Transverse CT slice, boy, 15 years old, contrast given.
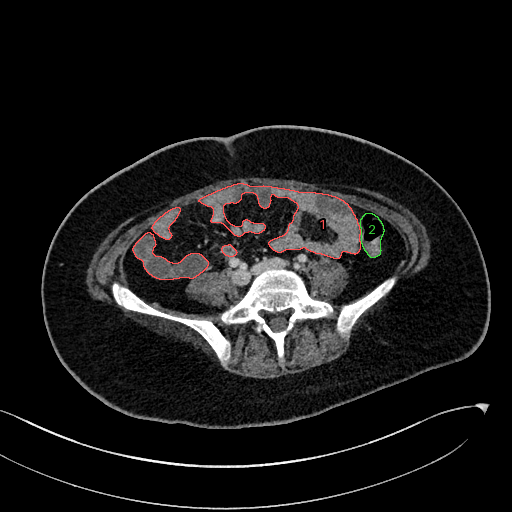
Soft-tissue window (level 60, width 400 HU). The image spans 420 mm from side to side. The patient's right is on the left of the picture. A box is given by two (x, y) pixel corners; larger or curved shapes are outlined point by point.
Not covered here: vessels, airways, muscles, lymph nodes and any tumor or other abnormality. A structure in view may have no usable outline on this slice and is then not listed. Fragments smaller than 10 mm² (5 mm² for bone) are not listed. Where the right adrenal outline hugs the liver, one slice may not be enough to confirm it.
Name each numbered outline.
1: small intestine
2: large intestine
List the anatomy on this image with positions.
- Small intestine: outline (147, 232) (153, 234) (156, 244) (152, 252) (156, 256) (161, 256) (170, 262) (177, 263) (190, 253) (199, 253) (208, 261) (207, 267) (193, 278) (180, 277) (173, 279) (159, 279) (152, 276) (146, 271) (143, 266) (143, 262) (135, 256) (132, 250) (135, 243); outline (175, 207) (179, 207) (180, 211) (175, 220) (168, 228) (172, 235) (171, 237) (169, 239) (165, 239) (155, 233) (151, 227) (160, 216) (168, 210); outline (237, 183) (322, 193) (343, 200) (351, 208) (359, 225) (359, 251) (355, 254) (343, 251) (339, 258) (333, 258) (304, 247) (281, 252) (273, 250) (268, 242) (287, 231) (298, 207) (289, 198) (273, 194) (266, 208) (259, 205) (257, 196) (252, 192) (245, 192) (238, 202) (223, 206) (226, 219) (235, 226) (240, 226) (245, 219) (265, 225) (259, 233) (249, 231) (240, 236) (234, 235) (222, 223) (211, 222) (213, 209) (198, 200); (221, 244)-(237, 256)
- Large intestine: (359, 213)-(384, 257)
- Skeleton: outline (115, 284) (120, 288) (128, 290) (145, 304) (164, 314) (190, 320) (205, 320) (211, 322) (229, 344) (225, 348) (221, 358) (218, 356) (208, 341) (191, 326) (181, 321) (163, 316) (128, 309) (122, 304) (118, 303) (113, 292) (113, 286); outline (268, 270) (292, 272) (301, 280) (307, 294) (313, 300) (324, 302) (331, 307) (331, 311) (329, 310) (325, 315) (319, 317) (297, 318) (289, 329) (290, 317) (295, 311) (292, 307) (275, 311) (259, 309) (257, 314) (274, 333) (282, 331) (286, 333) (283, 338) (281, 356) (278, 354) (274, 339) (259, 322) (254, 319) (244, 322) (230, 322) (222, 319) (223, 314) (243, 299) (255, 279); outline (390, 280) (393, 280) (392, 285) (377, 300) (367, 307) (356, 318) (349, 328) (346, 328) (343, 331) (341, 331) (339, 329) (338, 319) (344, 307) (359, 301) (370, 294) (379, 286)
- Outer skin contour: outline (279, 124) (332, 130) (382, 146) (418, 166) (448, 193) (475, 235) (489, 280) (491, 307) (481, 343) (459, 361) (312, 417) (279, 425) (211, 429) (141, 419) (113, 409) (88, 392) (68, 372) (58, 358) (46, 328) (42, 309) (42, 273) (58, 227) (88, 191) (156, 150) (192, 138) (230, 136)